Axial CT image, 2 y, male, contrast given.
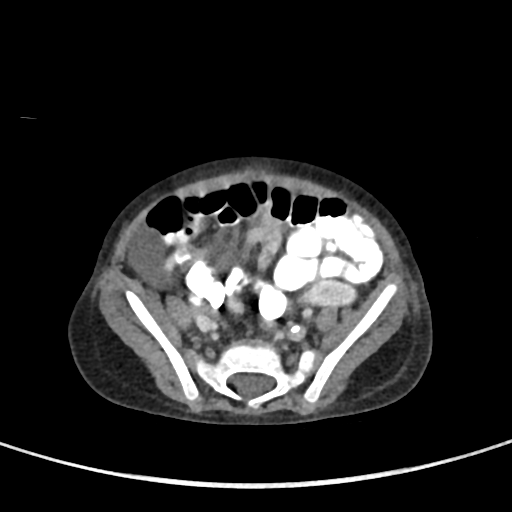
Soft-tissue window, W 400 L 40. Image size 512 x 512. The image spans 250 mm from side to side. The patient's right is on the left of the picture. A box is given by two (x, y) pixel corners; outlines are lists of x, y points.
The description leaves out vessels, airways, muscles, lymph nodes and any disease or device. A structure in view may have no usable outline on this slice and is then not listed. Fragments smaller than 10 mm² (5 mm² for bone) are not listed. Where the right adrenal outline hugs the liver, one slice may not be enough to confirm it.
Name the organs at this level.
Small intestine, large intestine and left kidney.
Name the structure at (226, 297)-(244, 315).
Large intestine.
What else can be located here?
- Small intestine: outline (246, 179) (266, 180) (319, 197) (341, 198) (365, 219) (377, 238) (383, 253) (380, 270) (362, 283) (327, 277) (289, 292) (287, 294) (298, 309) (294, 319) (282, 316) (265, 319) (259, 312) (258, 296) (248, 289) (241, 294) (227, 295) (218, 308) (212, 307) (204, 297) (187, 288) (178, 265) (170, 271) (163, 268) (162, 264) (172, 248) (148, 229) (144, 218) (158, 200) (170, 194) (193, 195); 51.9 cm²
- Left kidney: (297, 280)-(355, 305); 2.8 cm²
- Bones: outline (128, 291) (132, 292) (139, 299) (167, 340) (183, 360) (197, 391) (197, 395) (194, 398) (190, 399) (187, 397) (178, 375) (165, 350) (133, 310) (126, 295) (126, 292); outline (240, 346) (253, 349) (269, 349) (277, 357) (279, 370) (290, 378) (293, 378) (300, 369) (300, 361) (305, 352) (311, 352) (313, 359) (311, 366) (301, 372) (303, 379) (299, 383) (292, 385) (280, 395) (250, 405) (250, 400) (270, 392) (277, 386) (277, 380) (272, 375) (260, 371) (236, 371) (230, 374) (225, 380) (225, 385) (239, 397) (236, 399) (216, 390) (198, 372) (200, 362) (211, 369) (216, 368) (227, 351); outline (392, 284) (395, 286) (395, 290) (382, 310) (337, 361) (319, 391) (316, 399) (313, 401) (308, 400) (305, 397) (305, 394) (313, 382) (324, 359) (355, 328) (384, 289)
- Skin surface: outline (230, 156) (276, 156) (321, 166) (364, 188) (397, 221) (423, 280) (432, 332) (431, 353) (425, 370) (402, 397) (364, 413) (307, 423) (212, 425) (161, 417) (119, 405) (97, 393) (80, 374) (68, 342) (68, 323) (116, 217) (139, 194) (168, 176) (202, 162)